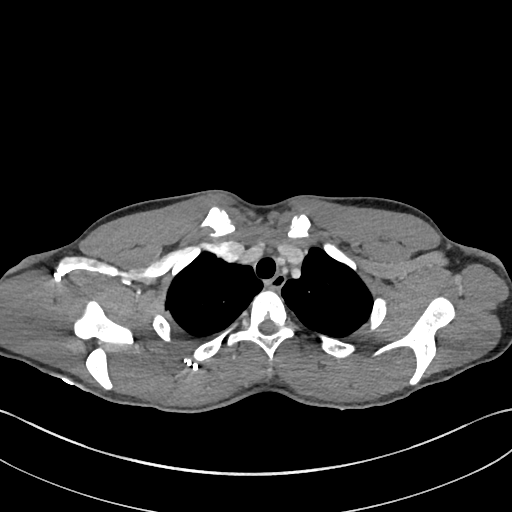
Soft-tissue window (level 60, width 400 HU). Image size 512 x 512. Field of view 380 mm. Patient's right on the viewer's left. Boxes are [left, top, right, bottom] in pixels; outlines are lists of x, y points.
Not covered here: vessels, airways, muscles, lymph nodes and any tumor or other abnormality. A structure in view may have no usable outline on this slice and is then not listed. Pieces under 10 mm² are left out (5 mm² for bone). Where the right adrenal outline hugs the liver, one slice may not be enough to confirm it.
CT, axial slice, 15-year-old male, contrast given.
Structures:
Spinal canal: [260, 320, 275, 334]
Right lung: outline 204,252 228,264 250,266 261,283 261,288 226,327 206,335 195,335 174,318 166,307 166,300 173,280
Left lung: outline 312,248 322,250 330,258 350,268 371,297 371,310 367,318 356,329 341,337 321,333 306,326 284,300 284,285 301,276 302,263
Esophagus: [268, 274, 285, 289]
Skeleton: outline 91,301 94,301 98,304 108,319 126,328 131,333 133,341 130,344 105,342 95,336 85,339 79,337 75,333 74,325 84,315 87,305; outline 98,348 103,350 106,356 107,373 112,385 108,389 101,385 86,367 86,360 88,356; [153, 315, 169, 341]; outline 195,248 199,249 199,253 175,274 172,274 173,265; outline 225,332 227,332 222,338 219,348 213,355 202,360 196,359 194,357 195,351 201,345 215,339; outline 213,207 216,207 220,211 223,210 227,214 228,219 230,221 229,222 234,227 233,231 220,236 213,236 211,234 213,234 215,230 208,225 202,225 209,211; outline 266,291 273,292 280,299 286,316 283,326 289,328 293,332 290,337 286,337 278,344 271,358 259,344 250,339 242,339 228,344 228,339 232,334 245,331 250,326 253,302 258,295 with a hole 267,316 280,328 276,333 270,336 263,335 257,329 258,324; [288, 214, 310, 238]; [322, 336, 353, 357]; outline 326,244 332,245 350,259 355,264 355,268 332,257 324,248; [371, 298, 386, 329]; outline 440,297 446,299 452,305 454,316 444,326 436,330 434,334 435,354 420,378 412,384 410,380 415,373 417,362 415,352 411,347 402,345 375,354 384,346 406,336 430,303
Outer skin contour: outline 206,190 229,192 254,204 273,204 300,195 360,196 394,200 416,208 448,238 493,255 510,274 510,347 489,361 383,405 357,409 322,407 265,391 222,407 192,413 110,401 23,361 0,354 1,274 29,256 68,244 115,210 148,200